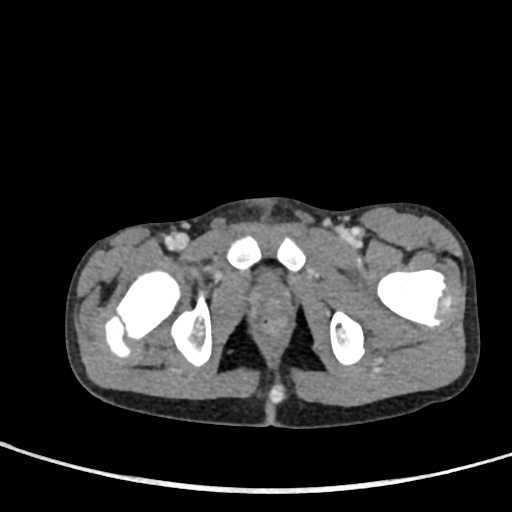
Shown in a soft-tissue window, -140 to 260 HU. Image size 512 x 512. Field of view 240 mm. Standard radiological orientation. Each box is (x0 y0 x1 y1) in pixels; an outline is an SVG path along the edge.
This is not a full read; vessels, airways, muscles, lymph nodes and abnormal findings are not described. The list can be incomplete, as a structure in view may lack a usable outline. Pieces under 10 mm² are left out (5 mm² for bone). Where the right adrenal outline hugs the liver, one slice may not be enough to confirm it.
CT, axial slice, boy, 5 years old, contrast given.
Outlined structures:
Rectum: (254 310 289 344)
Prostate: (250 272 290 308)
Right proximal femur: outline M154 270L167 272L175 279L180 289V297L171 312L140 338L127 337L124 333L121 338L131 353L128 357H120L108 346L104 333L105 324L135 280L140 275Z
Left proximal femur: outline M428 269L443 275L451 303L443 320L435 326L414 321L394 312L381 301L377 293L379 281L391 272H416Z
Other bones: (172 298 211 365); (228 237 260 269); (278 239 305 270); (330 312 363 364)
Outer skin contour: outline M257 197L290 198L336 210L404 202L430 208L448 220L469 250L476 279L480 350L475 371L466 386L449 399L398 419L336 431L230 427L177 421L121 409L91 394L71 368L64 332L70 281L87 250L103 237L128 226L188 218L228 202Z